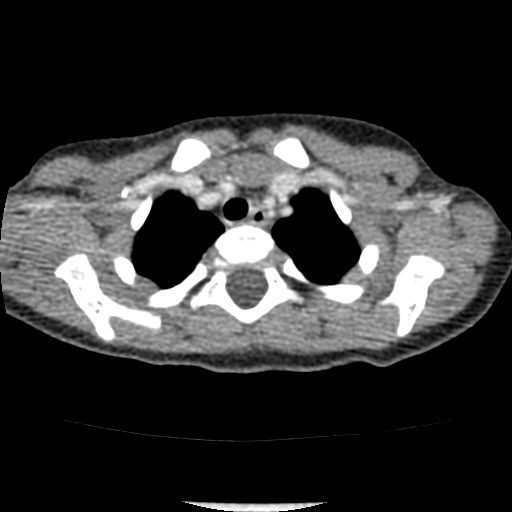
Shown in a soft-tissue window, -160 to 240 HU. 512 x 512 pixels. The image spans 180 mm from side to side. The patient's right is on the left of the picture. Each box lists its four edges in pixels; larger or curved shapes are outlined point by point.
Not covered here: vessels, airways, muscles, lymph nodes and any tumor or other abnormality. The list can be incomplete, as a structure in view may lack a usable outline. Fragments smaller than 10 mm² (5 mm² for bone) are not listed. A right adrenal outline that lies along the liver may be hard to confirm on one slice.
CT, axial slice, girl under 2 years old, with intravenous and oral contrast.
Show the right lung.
Outline (170, 192) (188, 199) (199, 211) (212, 215) (223, 229) (204, 249) (190, 271) (178, 282) (165, 287) (136, 269) (134, 246) (154, 205).
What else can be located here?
Vertebral canal: left=228, top=271, right=265, bottom=304
Esophagus: left=252, top=210, right=265, bottom=224
Left lung: outline (306, 190) (313, 190) (328, 201) (357, 247) (358, 255) (355, 261) (332, 283) (318, 283) (309, 279) (273, 235) (275, 225) (295, 213) (293, 200)
Bone: outline (76, 254) (83, 254) (87, 258) (96, 276) (98, 287) (106, 297) (128, 309) (147, 312) (158, 317) (160, 320) (159, 326) (152, 327) (113, 314) (107, 320) (113, 332) (113, 337) (105, 339) (99, 335) (93, 322) (76, 302) (68, 283) (55, 274) (56, 270) (68, 258); left=115, top=257, right=134, bottom=283; left=131, top=202, right=150, bottom=229; outline (199, 264) (203, 265) (206, 268) (205, 276) (192, 285) (184, 293) (184, 295) (177, 304) (166, 307) (154, 306) (151, 304) (151, 298) (154, 294) (161, 290) (168, 290) (180, 284) (195, 270); left=172, top=139, right=209, bottom=171; outline (271, 267) (275, 269) (286, 287) (295, 294) (297, 299) (287, 299) (277, 303) (250, 322) (238, 319) (217, 304) (207, 303) (195, 307) (192, 307) (190, 304) (192, 298) (202, 290) (212, 277) (217, 272) (222, 272) (225, 277) (225, 291) (231, 300) (240, 309) (247, 310) (253, 308) (268, 291) (265, 269); left=216, top=225, right=273, bottom=263; left=274, top=138, right=308, bottom=167; left=283, top=259, right=303, bottom=279; left=323, top=284, right=361, bottom=303; left=330, top=192, right=351, bottom=222; left=359, top=246, right=378, bottom=273; outline (412, 256) (425, 256) (432, 259) (441, 265) (443, 273) (428, 285) (423, 309) (409, 331) (403, 335) (398, 335) (397, 330) (400, 322) (399, 306) (393, 301) (385, 300) (393, 291) (397, 277)
Body surface (skin): outline (270, 112) (354, 118) (400, 136) (441, 175) (480, 195) (510, 224) (510, 284) (478, 321) (428, 351) (394, 363) (351, 364) (314, 371) (229, 373) (115, 357) (51, 337) (1, 306) (4, 300) (0, 272) (0, 229) (4, 211) (1, 201) (43, 155) (71, 142) (140, 134) (202, 117)